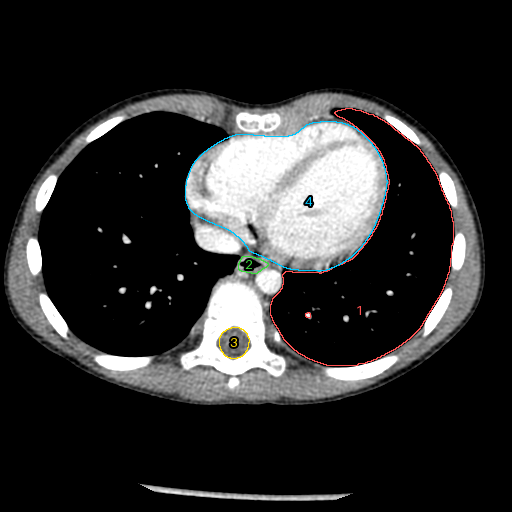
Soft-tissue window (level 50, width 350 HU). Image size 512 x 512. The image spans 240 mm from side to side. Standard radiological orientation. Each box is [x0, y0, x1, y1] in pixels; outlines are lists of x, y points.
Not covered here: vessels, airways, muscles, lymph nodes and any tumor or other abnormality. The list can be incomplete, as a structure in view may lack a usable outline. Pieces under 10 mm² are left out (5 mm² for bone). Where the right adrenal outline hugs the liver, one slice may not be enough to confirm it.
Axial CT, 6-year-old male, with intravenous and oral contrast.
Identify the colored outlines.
1: left lung
2: esophagus
3: spinal canal
4: heart
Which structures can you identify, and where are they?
- Right lung: outline 151,112 179,114 215,126 225,133 224,139 201,151 192,162 183,183 183,197 196,245 212,254 236,256 237,260 230,273 216,279 200,315 176,344 149,355 117,355 80,338 52,301 42,269 40,222 58,179 84,148 122,122; 71.5 cm²
- Heart: outline 320,121 342,122 360,131 377,150 386,173 385,195 375,225 362,246 342,263 319,271 283,267 249,251 232,232 197,216 188,208 185,185 190,168 204,151 217,142 235,134 287,136 306,124; 49.0 cm²
- Spinal canal: [219, 327, 249, 358]
- Esophagus: [238, 256, 268, 273]
- Left lung: outline 345,108 377,116 420,149 435,171 449,204 453,243 443,289 420,328 409,339 365,363 326,365 298,353 283,339 270,315 270,304 282,287 285,271 320,273 351,259 370,237 382,213 389,183 384,160 360,130 334,113; 51.0 cm²
- Bones: [26, 239, 41, 274]; [35, 176, 55, 210]; outline 42,294 49,299 65,322 67,327 65,336 61,335 55,329 44,313 40,304 40,296; [86, 117, 121, 141]; [96, 355, 149, 370]; outline 228,282 244,285 258,300 265,346 284,362 279,375 258,366 235,375 222,372 208,364 184,367 182,357 196,350 202,343 204,324 209,316 208,309 213,296 221,285 with a hole 233,325 247,334 252,345 243,355 231,360 215,343 220,334; [228, 378, 238, 387]; [236, 113, 280, 131]; [274, 333, 279, 340]; outline 390,356 395,356 396,360 383,371 371,377 358,380 342,380 332,377 327,372 328,369 359,366; outline 386,116 391,116 407,126 416,135 419,142 417,143 407,137 390,123 386,119; outline 448,288 451,290 451,297 449,303 439,321 425,335 424,331 426,320 442,294; [440, 173, 457, 206]; [452, 233, 465, 269]
- Skin surface: outline 324,88 368,94 413,118 445,150 473,200 481,225 485,256 481,295 463,327 430,357 379,387 334,401 303,405 200,405 147,395 98,378 41,345 19,324 1,294 1,256 31,183 55,150 82,124 114,104 157,90 200,90 262,103